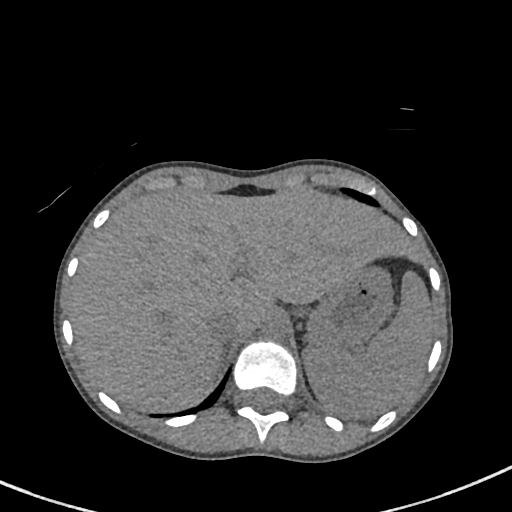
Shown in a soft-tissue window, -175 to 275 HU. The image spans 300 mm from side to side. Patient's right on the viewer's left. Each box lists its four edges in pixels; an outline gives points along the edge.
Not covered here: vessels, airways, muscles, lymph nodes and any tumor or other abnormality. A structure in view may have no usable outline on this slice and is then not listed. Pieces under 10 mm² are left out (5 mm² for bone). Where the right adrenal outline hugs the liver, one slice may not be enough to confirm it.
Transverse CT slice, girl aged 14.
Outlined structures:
Liver: outline (171, 189) (234, 197) (260, 197) (311, 189) (360, 202) (394, 221) (418, 248) (424, 263) (400, 255) (378, 257) (357, 267) (312, 301) (297, 304) (278, 300) (259, 311) (238, 334) (223, 344) (213, 383) (198, 403) (165, 413) (132, 409) (104, 393) (82, 367) (70, 320) (70, 291) (86, 246) (113, 213) (138, 196)
Right lung: left=203, top=385, right=222, bottom=406
Right adrenal gland: left=217, top=343, right=229, bottom=375
Spinal canal: outline (256, 387) (267, 387) (277, 392) (280, 398) (280, 406) (276, 411) (269, 413) (261, 413) (255, 411) (248, 404) (248, 394) (252, 389)
Spleen: outline (411, 270) (424, 282) (432, 314) (433, 333) (423, 381) (404, 401) (381, 415) (364, 420) (341, 419) (325, 408) (314, 394) (304, 368) (303, 348) (312, 346) (363, 352) (372, 337) (398, 313) (402, 277)
Stomach: outline (369, 265) (384, 268) (392, 283) (391, 309) (380, 327) (355, 345) (309, 343) (307, 325) (315, 307) (347, 276)
Left lung: left=347, top=191, right=374, bottom=204
Bones: left=62, top=320, right=72, bottom=343; left=68, top=258, right=77, bottom=275; left=93, top=210, right=108, bottom=227; left=99, top=392, right=119, bottom=412; left=166, top=415, right=195, bottom=426; outline (259, 342) (276, 344) (283, 348) (293, 359) (295, 365) (295, 384) (293, 391) (290, 393) (280, 393) (266, 385) (250, 389) (242, 389) (237, 385) (234, 371) (238, 358) (244, 349) (253, 343); outline (243, 407) (250, 407) (255, 412) (263, 416) (266, 416) (277, 411) (281, 411) (285, 413) (288, 418) (286, 420) (277, 421) (272, 424) (267, 431) (264, 439) (260, 440) (258, 431) (254, 423) (249, 418) (238, 413) (238, 410); left=325, top=417, right=342, bottom=431; left=372, top=412, right=395, bottom=431; left=403, top=218, right=417, bottom=235; left=428, top=341, right=441, bottom=370; left=429, top=268, right=439, bottom=289
Skin surface: outline (313, 158) (350, 164) (379, 180) (423, 227) (441, 258) (451, 298) (451, 354) (438, 386) (425, 404) (383, 441) (355, 455) (322, 463) (259, 455) (228, 459) (184, 457) (128, 435) (101, 418) (71, 380) (58, 351) (53, 322) (56, 279) (62, 258) (93, 208) (126, 177) (152, 164) (186, 160) (256, 170)